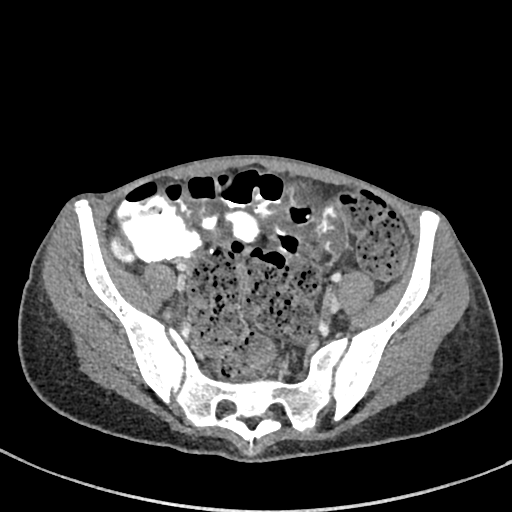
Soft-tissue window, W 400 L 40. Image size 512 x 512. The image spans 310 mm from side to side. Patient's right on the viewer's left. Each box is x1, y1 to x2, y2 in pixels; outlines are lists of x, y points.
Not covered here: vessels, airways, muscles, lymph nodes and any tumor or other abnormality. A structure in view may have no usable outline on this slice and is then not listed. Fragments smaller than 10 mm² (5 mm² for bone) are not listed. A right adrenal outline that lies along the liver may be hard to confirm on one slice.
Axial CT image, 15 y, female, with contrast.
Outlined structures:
| Label | Position |
|---|---|
| Large intestine | x1=108 y1=232 x2=135 y2=262; outline [230, 239, 275, 250, 289, 258, 308, 260, 316, 264, 322, 273, 322, 282, 313, 300, 316, 325, 310, 339, 296, 345, 253, 323, 251, 327, 254, 330, 266, 334, 273, 341, 277, 356, 261, 373, 231, 381, 215, 375, 192, 342, 186, 297, 187, 277, 196, 256, 209, 246]; outline [362, 187, 387, 200, 402, 220, 409, 255, 404, 271, 396, 277, 377, 277, 364, 271, 358, 264, 356, 242, 359, 235, 344, 220, 336, 203, 336, 196, 340, 192] |
| Small intestine | outline [236, 167, 269, 169, 289, 180, 311, 182, 333, 192, 335, 209, 350, 235, 349, 247, 339, 263, 325, 271, 312, 259, 289, 256, 277, 249, 236, 237, 219, 239, 189, 260, 146, 262, 136, 255, 129, 240, 118, 229, 116, 207, 136, 185, 150, 180, 191, 178] |
| Bones | outline [83, 199, 91, 210, 102, 259, 112, 283, 132, 307, 164, 327, 171, 346, 183, 360, 179, 386, 175, 391, 173, 387, 170, 388, 167, 402, 143, 378, 123, 324, 87, 280, 75, 205]; outline [170, 329, 181, 338, 204, 376, 233, 385, 260, 381, 298, 384, 307, 378, 311, 359, 318, 350, 343, 338, 347, 343, 332, 366, 329, 398, 315, 414, 314, 424, 301, 431, 296, 429, 285, 406, 274, 401, 259, 414, 235, 417, 251, 431, 264, 420, 280, 424, 274, 431, 258, 438, 255, 436, 251, 445, 248, 439, 231, 429, 217, 424, 197, 426, 188, 418, 177, 400, 187, 377, 186, 360] with a hole [223, 399, 232, 401, 236, 411, 219, 420, 215, 416, 215, 407]; outline [424, 211, 430, 211, 439, 218, 434, 233, 426, 294, 416, 309, 389, 337, 365, 393, 336, 420, 334, 388, 337, 369, 352, 338, 387, 319, 403, 297, 416, 259, 420, 216] |
| Skin surface | outline [229, 155, 279, 156, 325, 166, 377, 190, 439, 212, 450, 224, 478, 273, 495, 318, 502, 350, 502, 373, 499, 385, 487, 404, 468, 418, 421, 437, 265, 463, 242, 463, 192, 455, 129, 441, 81, 425, 48, 406, 32, 389, 20, 364, 18, 314, 34, 255, 61, 209, 80, 194, 133, 186, 173, 166] |